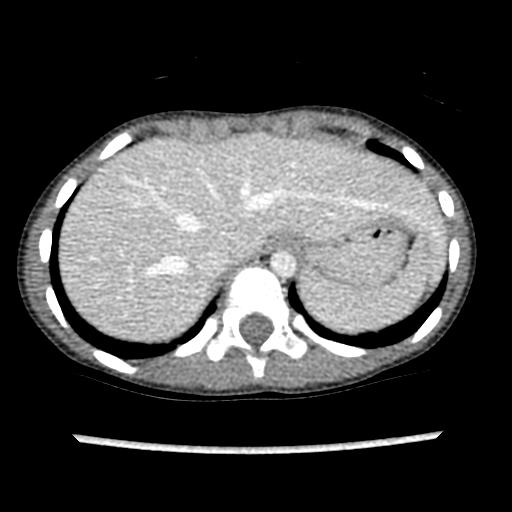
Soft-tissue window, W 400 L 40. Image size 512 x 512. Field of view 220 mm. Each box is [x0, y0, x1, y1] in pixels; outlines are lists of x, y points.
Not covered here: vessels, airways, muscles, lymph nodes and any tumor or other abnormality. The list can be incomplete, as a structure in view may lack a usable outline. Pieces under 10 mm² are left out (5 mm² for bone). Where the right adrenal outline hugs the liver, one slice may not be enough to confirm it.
Axial CT image, girl, 4 years old, IV and oral contrast given.
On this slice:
[{"structure": "spinal canal", "location": ["[239, 314, 273, 345]"]},
{"structure": "right lung", "location": ["[71, 314, 89, 332]", "[113, 342, 140, 355]"]},
{"structure": "left lung", "location": ["[291, 294, 298, 305]", "[375, 146, 397, 157]", "outline 438,293 438,299 435,305 424,320 413,331 394,341 387,341 384,338 383,334 385,331 412,316"]},
{"structure": "esophagus", "location": ["[265, 234, 299, 253]"]},
{"structure": "liver", "location": ["outline 248,131 290,138 305,137 315,132 329,134 391,160 419,177 439,206 447,235 445,267 429,297 424,300 431,272 426,236 413,233 399,221 371,219 328,241 313,241 288,231 272,232 250,259 225,271 218,288 196,319 169,339 156,342 125,339 109,334 85,319 68,297 60,265 64,219 84,184 107,161 153,137 208,143"]},
{"structure": "spleen", "location": ["outline 418,236 425,239 427,271 416,304 403,317 372,328 343,330 319,319 303,302 299,292 302,266 309,264 324,276 345,284 382,285 402,268"]},
{"structure": "stomach", "location": ["outline 370,221 392,223 402,228 409,237 403,260 397,271 388,279 381,283 347,282 332,277 309,262 307,255 312,244 331,243"]},
{"structure": "bones", "location": ["[39, 229, 51, 262]", "[46, 287, 66, 326]", "[55, 179, 76, 207]", "[94, 350, 135, 373]", "[100, 133, 130, 159]", "outline 210,318 216,321 216,329 201,349 199,351 185,356 176,355 176,351 182,345 194,338 201,331 206,322", "outline 256,267 270,272 284,289 282,299 288,309 287,325 291,332 305,343 306,349 296,358 276,348 262,350 262,345 274,331 274,325 268,316 259,311 252,311 245,314 238,323 238,331 249,349 232,344 219,359 213,360 209,357 207,349 213,340 218,339 223,330 223,314 230,304 231,286 241,271", "[247, 355, 265, 376]", "outline 298,315 303,319 311,331 320,338 361,349 364,353 358,356 347,357 330,351 321,344 314,341 293,324 294,319", "[403, 147, 423, 168]", "[412, 308, 441, 342]", "[439, 191, 453, 216]", "[449, 239, 459, 271]"]},
{"structure": "skin surface", "location": ["outline 302,105 350,108 380,120 424,149 459,190 473,225 475,267 457,315 429,348 401,365 328,393 221,398 149,389 102,373 71,359 43,333 29,314 20,293 18,249 24,226 37,200 76,156 110,130 148,114 174,110 255,112"]}]